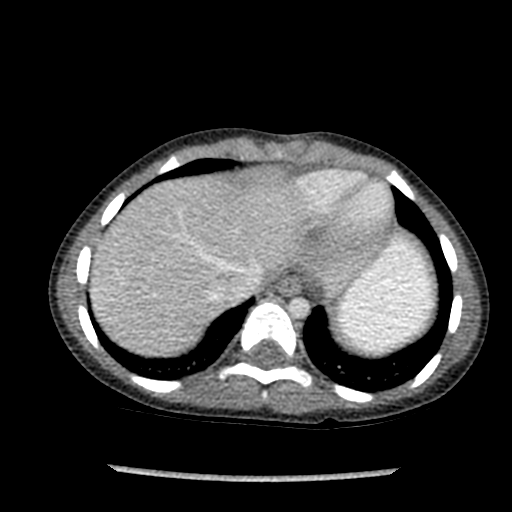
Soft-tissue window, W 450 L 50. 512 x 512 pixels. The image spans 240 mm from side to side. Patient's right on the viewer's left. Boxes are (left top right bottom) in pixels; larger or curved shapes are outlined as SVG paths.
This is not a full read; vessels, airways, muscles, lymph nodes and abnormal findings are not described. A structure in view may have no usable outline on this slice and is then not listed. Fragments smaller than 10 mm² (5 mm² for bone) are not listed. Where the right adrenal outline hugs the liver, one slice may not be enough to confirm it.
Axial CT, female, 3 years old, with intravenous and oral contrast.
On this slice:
| Organ or tissue | Where |
|---|---|
| Spinal canal | (249 340 284 370) |
| Right lung | outline M243 304L247 306L243 321L217 358L201 369L171 379L150 377L130 370L105 349L97 333L99 330L115 345L140 358H178L188 354L201 342L208 328L218 317Z; outline M204 158L229 160L232 163L227 167L206 173L181 175L177 177L167 178L164 177L165 174L176 168L183 166L194 160Z |
| Left lung | outline M394 189L417 206L437 237L451 277V305L441 343L417 373L397 385L364 391L342 384L322 371L308 354L303 330L313 309L319 306L325 314L327 332L341 351L365 360H381L414 344L434 325L440 309L436 267L423 241L398 221Z |
| Heart | outline M326 167L360 169L390 185L394 213L391 226L384 235L347 244L310 232L306 213L290 176L299 171Z |
| Esophagus | (276 273 306 296) |
| Liver | outline M268 163H283L289 168L287 182L299 203L305 232L309 236L346 247L364 246L380 240L366 262L327 301L312 275L288 266L246 298L211 318L197 343L178 355H140L112 340L94 311L89 293L94 253L111 222L138 195L163 180L217 174L224 182L235 185L253 166Z |
| Stomach | outline M395 232L414 237L424 248L436 279L435 310L429 326L415 339L388 351L361 354L338 339L331 310L387 236Z |
| Bones | (76 247 90 282); (78 306 97 347); (101 194 123 224); (133 376 178 392); (160 156 179 172); outline M240 363H245L265 371L278 368L283 369L288 367H294L306 373L310 377L311 382L305 386L293 379L284 378L275 379L270 382L263 383L246 374L239 373H228L223 378L220 377V374L223 370Z; (242 302 296 354); (336 386 370 402); (386 171 413 197); (412 355 440 386); (440 235 457 270); (449 296 462 331) |
| Skin surface | outline M216 128H246L275 133L320 131L348 136L399 160L441 200L463 229L479 259L489 303L487 328L481 347L467 371L450 390L414 409L364 421L284 423L206 417L163 411L138 403L105 385L76 359L56 327L49 303L52 264L68 230L91 200L135 161L170 140Z |